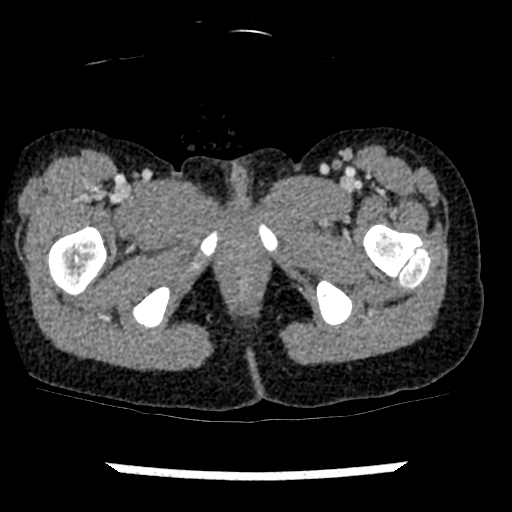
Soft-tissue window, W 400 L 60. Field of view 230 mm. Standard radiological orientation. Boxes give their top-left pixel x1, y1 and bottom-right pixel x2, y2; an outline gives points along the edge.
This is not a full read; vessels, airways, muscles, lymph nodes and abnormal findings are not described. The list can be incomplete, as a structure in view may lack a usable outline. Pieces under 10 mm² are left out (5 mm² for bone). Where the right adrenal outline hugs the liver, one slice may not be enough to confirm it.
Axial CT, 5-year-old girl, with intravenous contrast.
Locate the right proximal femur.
Outline [87, 226, 91, 226, 99, 232, 106, 249, 106, 257, 100, 269, 83, 291, 72, 294, 62, 289, 52, 277, 48, 264, 49, 251, 51, 246, 59, 239]; 5.7 cm².
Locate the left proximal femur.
Outline [374, 225, 386, 226, 419, 237, 429, 254, 429, 266, 425, 277, 418, 285, 410, 288, 402, 286, 397, 277, 394, 278, 388, 275, 368, 257, 363, 239, 367, 230]; 5.8 cm².
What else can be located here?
Rectum: x1=237 y1=272 x2=251 y2=289
Other bones: x1=133 y1=287 x2=169 y2=327; x1=201 y1=232 x2=217 y2=255; x1=259 y1=225 x2=277 y2=250; x1=316 y1=281 x2=352 y2=324
Skin surface: outline [367, 127, 406, 130, 434, 144, 461, 175, 473, 203, 480, 247, 482, 315, 471, 347, 461, 361, 441, 378, 412, 391, 322, 408, 264, 405, 216, 413, 145, 407, 69, 391, 41, 381, 30, 371, 1, 302, 4, 298, 0, 271, 1, 209, 22, 155, 38, 138, 63, 129, 92, 129, 138, 144, 179, 171, 188, 157, 231, 160, 268, 147, 283, 151, 297, 163, 324, 138, 337, 132]